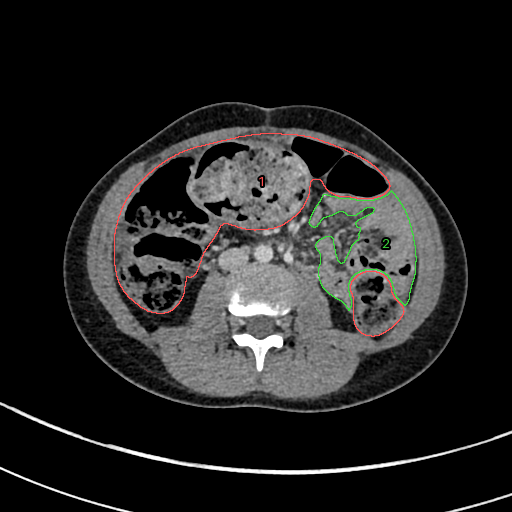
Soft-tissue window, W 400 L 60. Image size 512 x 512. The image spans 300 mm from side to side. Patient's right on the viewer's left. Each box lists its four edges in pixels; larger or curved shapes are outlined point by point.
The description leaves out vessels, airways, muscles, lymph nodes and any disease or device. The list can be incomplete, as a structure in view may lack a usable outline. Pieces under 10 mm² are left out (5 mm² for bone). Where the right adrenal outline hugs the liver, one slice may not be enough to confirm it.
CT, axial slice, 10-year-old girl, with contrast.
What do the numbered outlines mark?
1: large bowel
2: small bowel
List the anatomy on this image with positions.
- Large bowel: outline (260, 133) (310, 136) (343, 148) (374, 165) (388, 180) (389, 189) (373, 198) (338, 196) (329, 192) (319, 179) (313, 179) (303, 207) (284, 224) (255, 230) (227, 223) (221, 225) (203, 253) (196, 273) (186, 277) (183, 296) (172, 310) (156, 313) (140, 307) (123, 291) (114, 265) (115, 228) (130, 192) (155, 167) (179, 152); outline (365, 271) (376, 271) (387, 278) (394, 297) (402, 305) (404, 311) (400, 319) (391, 328) (374, 336) (361, 333) (356, 328) (353, 320) (353, 297) (350, 291) (350, 284) (358, 274)
- Small bowel: outline (391, 190) (405, 209) (415, 245) (415, 274) (409, 299) (404, 305) (396, 297) (386, 274) (376, 269) (365, 269) (349, 281) (351, 306) (348, 310) (322, 287) (318, 276) (320, 254) (315, 244) (319, 239) (331, 236) (337, 259) (343, 262) (359, 236) (360, 228) (355, 222) (374, 209) (367, 207) (356, 215) (339, 211) (324, 217) (315, 227) (308, 222) (310, 216) (323, 194) (373, 200)
- Bone: outline (235, 292) (239, 295) (240, 304) (246, 306) (252, 302) (260, 302) (268, 305) (272, 309) (277, 307) (277, 313) (275, 315) (267, 315) (262, 313) (254, 315) (234, 315) (229, 310) (228, 306); outline (240, 334) (249, 334) (258, 340) (262, 340) (271, 335) (278, 335) (282, 339) (282, 344) (280, 347) (271, 346) (266, 351) (263, 359) (262, 368) (259, 370) (256, 367) (256, 357) (253, 350) (249, 346) (239, 345) (234, 339) (234, 335)
- Body surface (skin): outline (222, 102) (267, 107) (319, 106) (344, 114) (393, 148) (442, 200) (463, 242) (467, 290) (463, 310) (451, 338) (436, 359) (414, 379) (371, 401) (331, 411) (200, 407) (172, 401) (134, 385) (103, 362) (86, 343) (70, 313) (63, 279) (66, 239) (81, 203) (95, 184) (139, 145) (181, 116)